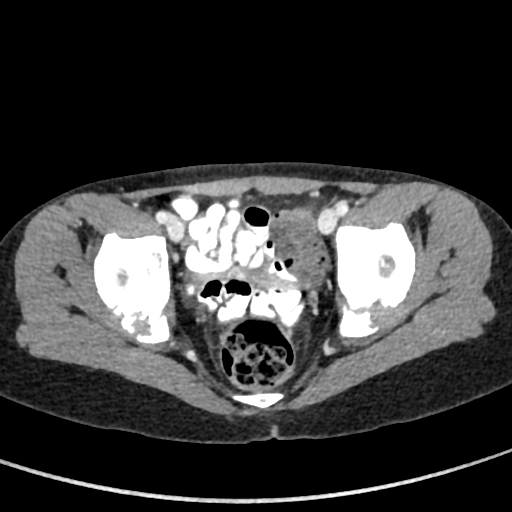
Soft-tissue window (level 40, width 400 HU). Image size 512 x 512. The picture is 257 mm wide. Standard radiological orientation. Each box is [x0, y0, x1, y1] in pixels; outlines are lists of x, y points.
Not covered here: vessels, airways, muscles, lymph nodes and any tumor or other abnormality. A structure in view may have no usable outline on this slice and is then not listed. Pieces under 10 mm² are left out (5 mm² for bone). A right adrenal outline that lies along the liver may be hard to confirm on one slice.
Axial CT, girl, 9 years old, with contrast.
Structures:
Small intestine: outline 181,194 189,194 202,208 213,201 236,199 269,209 268,232 273,238 275,253 283,267 310,292 294,326 287,327 276,318 264,315 248,315 221,324 184,300 182,280 188,230 185,220 171,203 175,196
Large intestine: outline 320,197 325,199 316,221 328,251 330,266 322,286 310,289 305,287 297,276 282,263 276,252 275,240 269,227 275,211 302,206
Rectum: outline 249,317 278,321 295,349 294,370 284,381 268,390 247,390 234,386 227,380 220,365 219,349 224,334 236,322
Skeleton: outline 108,234 127,239 159,236 164,240 169,275 169,295 162,310 168,329 164,340 153,343 142,341 140,338 150,331 148,322 137,318 132,329 127,330 122,325 122,318 100,296 94,277 94,262; [240, 394, 278, 407]; outline 392,223 403,228 413,248 413,275 409,287 396,305 375,301 367,308 372,328 370,333 345,335 340,326 348,303 338,283 336,233 343,226 376,230
Outer skin contour: outline 282,161 418,174 477,197 508,220 511,226 510,387 430,417 357,435 264,441 239,447 184,445 93,428 1,399 2,233 44,202 91,182 199,164